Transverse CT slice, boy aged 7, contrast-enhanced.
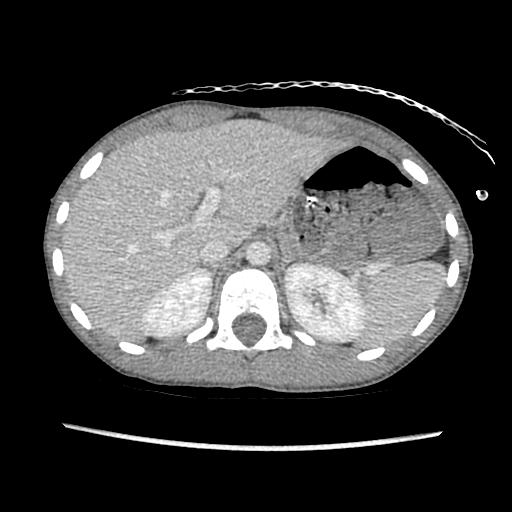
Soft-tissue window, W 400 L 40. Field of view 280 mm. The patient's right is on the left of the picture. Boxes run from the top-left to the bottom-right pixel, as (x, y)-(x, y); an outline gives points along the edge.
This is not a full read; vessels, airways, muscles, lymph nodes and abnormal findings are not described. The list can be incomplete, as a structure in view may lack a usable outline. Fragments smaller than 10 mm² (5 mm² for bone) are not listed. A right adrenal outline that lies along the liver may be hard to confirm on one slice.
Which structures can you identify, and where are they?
| Label | Position |
|---|---|
| Liver | outline (235, 120) (270, 122) (344, 139) (349, 143) (335, 148) (311, 167) (269, 217) (237, 247) (209, 264) (190, 267) (158, 287) (141, 316) (141, 341) (114, 335) (85, 311) (66, 277) (63, 233) (76, 197) (109, 155) (135, 140) (156, 132) |
| Right kidney | outline (199, 268) (209, 270) (212, 276) (209, 302) (200, 321) (191, 329) (171, 337) (158, 338) (146, 334) (143, 317) (156, 292) (182, 274) |
| Spinal canal | (234, 315)-(265, 341) |
| Left kidney | outline (297, 262) (331, 268) (353, 283) (365, 309) (365, 326) (355, 339) (345, 342) (326, 341) (310, 334) (296, 321) (288, 304) (286, 272) |
| Stomach | outline (356, 143) (367, 144) (393, 159) (432, 201) (445, 229) (443, 241) (433, 254) (387, 265) (344, 268) (314, 261) (299, 250) (289, 224) (289, 205) (294, 190) (321, 162) |
| Spleen | outline (426, 261) (438, 263) (445, 270) (443, 285) (430, 307) (399, 338) (377, 347) (357, 346) (355, 341) (364, 332) (368, 322) (366, 295) (372, 279) (386, 270) |
| Skeleton | (52, 249)-(63, 275); (56, 202)-(68, 223); (71, 304)-(90, 328); (80, 152)-(102, 178); (119, 341)-(144, 354); (187, 318)-(213, 343); outline (245, 269) (263, 272) (273, 284) (278, 304) (278, 325) (281, 333) (291, 339) (290, 347) (279, 345) (265, 350) (256, 348) (256, 343) (266, 331) (267, 323) (259, 313) (250, 311) (249, 308) (238, 314) (231, 323) (233, 334) (241, 342) (242, 348) (226, 349) (219, 346) (210, 349) (207, 346) (208, 340) (213, 339) (218, 332) (223, 286) (232, 274); (295, 331)-(314, 345); (357, 347)-(384, 360); (403, 159)-(427, 183); (412, 309)-(434, 335); (445, 213)-(458, 236); (446, 260)-(459, 285) |
| Outer skin contour | outline (200, 97) (250, 106) (322, 106) (358, 114) (404, 139) (449, 186) (471, 234) (473, 255) (467, 288) (446, 328) (398, 372) (374, 385) (334, 392) (280, 393) (252, 388) (154, 385) (112, 369) (66, 325) (52, 298) (43, 251) (46, 217) (56, 190) (88, 148) (119, 124) (157, 106) |